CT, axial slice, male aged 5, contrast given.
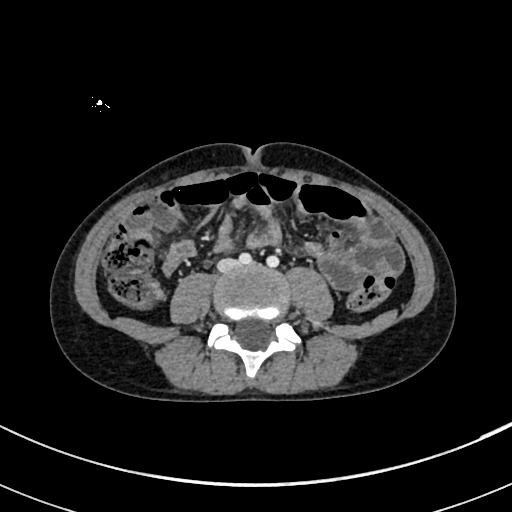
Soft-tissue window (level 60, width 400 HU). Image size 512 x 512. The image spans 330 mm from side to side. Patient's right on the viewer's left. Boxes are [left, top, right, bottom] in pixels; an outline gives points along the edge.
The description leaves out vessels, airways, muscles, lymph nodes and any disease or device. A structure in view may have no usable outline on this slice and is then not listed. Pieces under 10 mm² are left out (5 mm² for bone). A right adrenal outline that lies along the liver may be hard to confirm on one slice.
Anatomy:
| Organ or tissue | Where |
|---|---|
| Large intestine | outline 118,222 124,223 133,236 146,235 153,242 153,260 151,266 143,273 145,281 156,298 156,303 151,309 139,310 129,307 108,290 107,282 110,273 102,264 101,255; outline 367,274 390,274 395,277 396,284 391,293 382,302 366,311 356,312 348,308 346,305 346,300 348,296 359,287 362,278 |
| Small intestine | outline 242,171 268,172 300,181 325,183 352,193 395,232 404,255 402,272 398,275 365,273 353,289 335,288 312,256 297,255 293,249 306,241 317,242 326,249 330,232 345,225 323,215 306,215 302,219 296,214 292,201 278,203 272,210 278,219 280,245 270,244 256,249 246,248 248,235 257,225 266,226 268,223 249,205 240,209 230,207 233,223 230,235 237,248 231,252 213,251 226,212 223,204 195,234 194,229 208,214 209,208 201,205 180,207 187,223 181,220 169,233 160,229 157,247 152,236 147,233 135,235 121,221 139,202 167,188; outline 146,272 148,272 159,283 162,288 164,295 161,299 158,299 148,282 145,276; outline 188,239 194,241 194,246 197,254 194,256 186,257 175,269 171,276 167,278 163,274 161,266 166,257 170,245 176,241 |
| Bones | outline 283,323 286,323 292,328 299,337 300,341 294,343 294,348 292,350 280,350 271,353 262,361 252,377 246,373 244,361 239,354 226,349 217,349 213,345 208,345 208,338 212,328 216,324 224,324 228,328 228,335 230,338 242,349 251,352 264,352 273,341 278,341 275,329; outline 267,307 276,308 278,310 277,315 267,319 260,317 257,314 252,314 246,315 238,319 234,319 225,313 225,310 227,308 252,310 255,308 262,309 |
| Skin surface | outline 275,142 302,144 339,158 400,200 433,232 447,256 455,285 453,325 440,351 418,372 389,387 305,401 147,399 112,390 78,370 64,354 54,334 50,317 50,286 58,258 83,220 127,182 180,152 216,143 256,147 |